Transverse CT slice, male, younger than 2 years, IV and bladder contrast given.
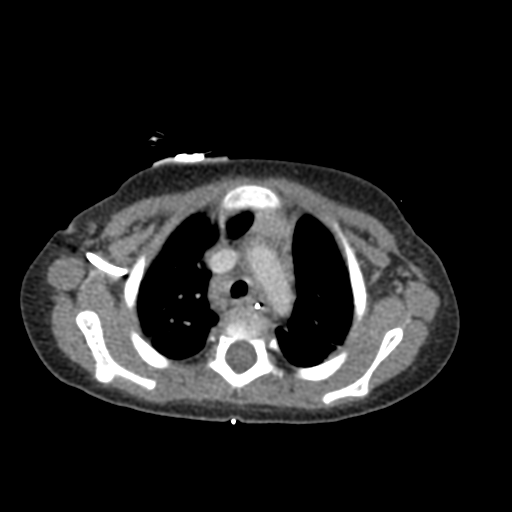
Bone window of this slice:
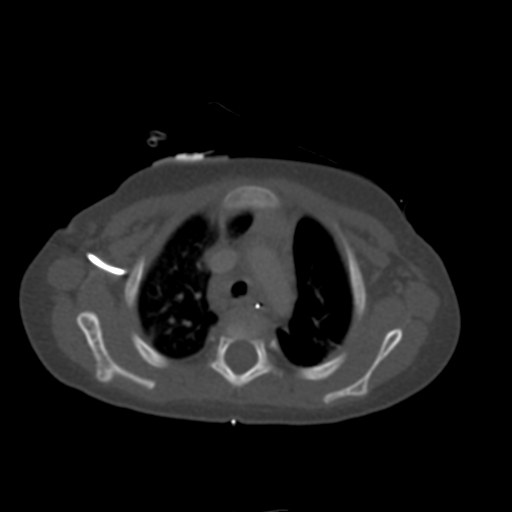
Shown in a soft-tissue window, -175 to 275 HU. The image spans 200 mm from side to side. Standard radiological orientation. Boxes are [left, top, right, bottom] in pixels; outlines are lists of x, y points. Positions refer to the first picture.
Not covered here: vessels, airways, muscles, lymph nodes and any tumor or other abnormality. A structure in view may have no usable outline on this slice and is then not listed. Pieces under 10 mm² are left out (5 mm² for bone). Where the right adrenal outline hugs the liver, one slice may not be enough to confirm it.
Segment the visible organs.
Right lung: outline 196,214 201,214 217,234 195,264 199,270 209,273 205,297 217,320 209,328 198,351 186,357 168,357 154,346 152,337 144,331 138,314 138,297 148,270 166,242 188,218; [228, 212, 251, 235]; about 12.3 cm² on this slice
Spinal canal: [226, 340, 256, 371]
Esophagus: [240, 294, 271, 313]
Thymus: outline 275,210 282,212 289,222 288,247 292,266 291,273 286,263 284,255 277,243 264,233 253,231 251,229 254,225 254,215 256,212 267,212; about 1.8 cm² on this slice
Left lung: outline 305,214 316,218 333,236 347,270 353,303 352,320 344,340 321,362 307,367 290,363 276,337 276,329 286,324 296,298 292,242 296,224; about 11.8 cm² on this slice
Skeleton: outline 86,310 94,312 97,315 100,321 105,347 111,358 124,369 140,377 153,380 155,385 151,389 120,375 115,375 108,382 100,381 96,377 96,360 87,344 83,332 76,323 77,315; [124, 257, 144, 307]; [131, 333, 167, 368]; outline 232,325 242,326 252,339 260,339 263,341 268,361 275,372 270,371 262,374 238,387 233,386 209,365 216,358 220,337 223,335 227,336 227,329 with a hole 242,338 246,338 254,346 257,354 257,361 245,372 236,374 225,362 224,356 228,346 236,339; [224, 186, 278, 208]; [299, 353, 345, 380]; outline 396,327 401,328 402,338 371,373 368,380 367,392 363,395 358,396 349,395 338,397 326,403 323,400 323,397 327,393 345,388 354,383 369,369 380,349 383,337 388,331; outline 344,240 351,250 355,261 358,265 361,278 363,281 363,286 365,289 365,307 363,313 359,317 356,310 354,291 352,287 352,281 350,278 348,258 346,248 344,245
Outer skin contour: outline 190,153 320,164 356,174 380,188 436,254 454,294 458,329 452,351 439,372 409,396 386,407 349,418 307,424 167,417 102,400 58,378 35,351 23,319 21,290 30,265 62,227 136,173 163,158